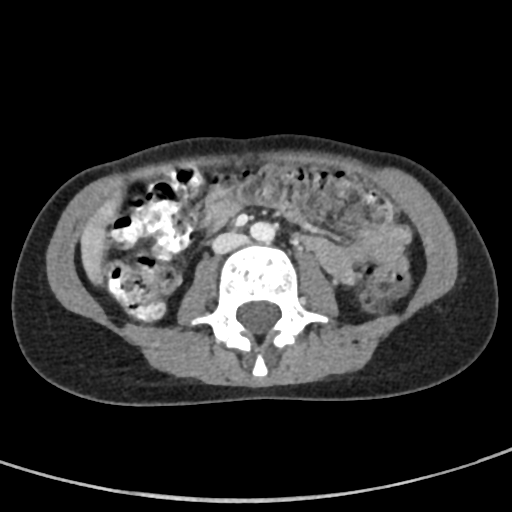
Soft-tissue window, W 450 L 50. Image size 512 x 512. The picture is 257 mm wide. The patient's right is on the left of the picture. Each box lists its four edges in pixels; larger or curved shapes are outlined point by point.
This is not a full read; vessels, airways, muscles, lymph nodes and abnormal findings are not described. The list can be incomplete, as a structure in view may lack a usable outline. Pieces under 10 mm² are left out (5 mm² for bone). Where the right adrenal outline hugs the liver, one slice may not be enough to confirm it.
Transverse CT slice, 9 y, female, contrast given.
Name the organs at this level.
Liver, small intestine and large intestine.
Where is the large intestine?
Outline (266, 163) (349, 170) (389, 200) (393, 219) (390, 223) (371, 223) (349, 232) (339, 232) (312, 221) (295, 207) (283, 209) (263, 205) (237, 186) (217, 183) (205, 196) (204, 231) (174, 259) (177, 286) (167, 300) (165, 313) (153, 322) (143, 322) (126, 313) (111, 296) (104, 280) (102, 258) (109, 222) (128, 206) (134, 196) (141, 194) (158, 178) (167, 176) (174, 168) (200, 166) (219, 171) (255, 170); outline (388, 261) (397, 262) (410, 273) (413, 282) (409, 293) (382, 313) (372, 313) (362, 310) (358, 302) (358, 286) (363, 275) (353, 270) (353, 266) (358, 263).
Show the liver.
Outline (121, 188) (124, 190) (121, 206) (108, 221) (104, 230) (101, 252) (101, 273) (103, 280) (101, 283) (95, 284) (88, 277) (82, 262) (82, 230) (89, 217) (102, 201) (112, 192).
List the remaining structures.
Small intestine: outline (218, 184) (226, 184) (240, 189) (255, 202) (255, 205) (238, 211) (219, 228) (208, 235) (206, 233) (207, 222) (205, 202) (210, 190); left=280, top=209, right=308, bottom=223; outline (399, 222) (408, 224) (413, 233) (405, 249) (410, 268) (396, 260) (357, 262) (351, 267) (352, 271) (361, 275) (361, 279) (355, 285) (343, 283) (328, 273) (319, 264) (314, 253) (307, 251) (304, 244) (292, 235) (295, 232) (305, 232) (343, 244) (347, 234) (365, 226)
Bones: outline (249, 246) (265, 246) (282, 251) (294, 270) (301, 307) (307, 312) (324, 316) (327, 321) (310, 321) (293, 337) (293, 343) (279, 347) (274, 339) (280, 331) (274, 326) (282, 316) (280, 307) (263, 299) (244, 302) (237, 307) (235, 318) (243, 327) (239, 333) (250, 343) (249, 350) (228, 347) (224, 341) (217, 339) (209, 323) (192, 323) (216, 310) (226, 261); left=253, top=356, right=267, bottom=376
Skin surface: outline (272, 132) (317, 134) (394, 152) (424, 166) (449, 188) (481, 235) (496, 277) (496, 322) (478, 357) (458, 374) (426, 389) (393, 397) (342, 401) (250, 399) (192, 405) (116, 405) (74, 395) (43, 378) (27, 361) (16, 339) (11, 297) (20, 251) (34, 220) (49, 198) (81, 171) (149, 146) (193, 136) (254, 136)